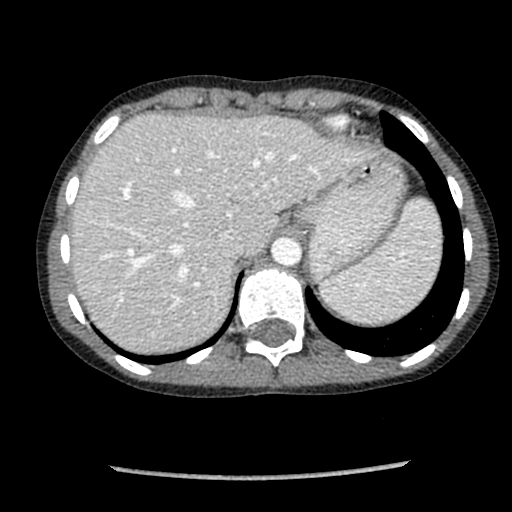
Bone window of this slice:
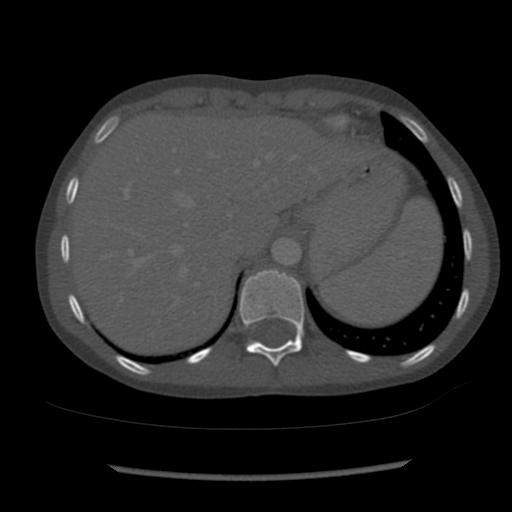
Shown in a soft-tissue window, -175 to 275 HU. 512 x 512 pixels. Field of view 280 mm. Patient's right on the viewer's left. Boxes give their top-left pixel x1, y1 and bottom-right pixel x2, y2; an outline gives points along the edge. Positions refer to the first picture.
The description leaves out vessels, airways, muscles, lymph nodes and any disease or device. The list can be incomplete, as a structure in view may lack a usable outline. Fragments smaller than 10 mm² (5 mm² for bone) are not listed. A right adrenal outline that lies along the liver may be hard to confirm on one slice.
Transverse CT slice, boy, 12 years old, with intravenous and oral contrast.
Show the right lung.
At x1=129 y1=355 x2=178 y2=363.
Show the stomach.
Outline [376, 158, 394, 160, 405, 175, 405, 192, 395, 223, 367, 253, 323, 279, 313, 279, 307, 259, 309, 231, 294, 219, 296, 210, 318, 199, 358, 166].
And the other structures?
- Liver: outline [141, 114, 292, 118, 323, 138, 372, 148, 379, 153, 328, 182, 307, 199, 277, 212, 278, 220, 263, 248, 234, 262, 229, 308, 221, 325, 212, 334, 177, 351, 144, 353, 118, 345, 92, 320, 74, 279, 70, 241, 74, 205, 91, 162, 123, 122]
- Vertebral canal: x1=257 y1=319 x2=289 y2=346
- Left lung: outline [384, 112, 401, 123, 423, 145, 439, 169, 457, 211, 463, 247, 461, 290, 447, 324, 422, 347, 396, 355, 365, 353, 334, 341, 318, 326, 306, 298, 309, 291, 330, 316, 344, 324, 365, 329, 385, 328, 418, 308, 438, 279, 446, 242, 442, 216, 418, 168, 386, 144, 380, 116]
- Heart: x1=316 y1=112 x2=372 y2=141
- Spleen: outline [417, 196, 433, 205, 441, 227, 439, 265, 431, 286, 412, 309, 386, 323, 369, 325, 339, 314, 322, 298, 319, 285, 379, 247, 394, 231, 405, 203]
- Bone: x1=60 y1=234 x2=70 y2=263; x1=65 y1=176 x2=79 y2=204; x1=68 y1=294 x2=85 y2=323; outline [113, 116, 117, 116, 118, 118, 117, 125, 102, 141, 96, 143, 94, 141, 94, 136, 97, 131, 109, 118]; x1=115 y1=355 x2=150 y2=375; x1=186 y1=348 x2=211 y2=364; outline [274, 268, 297, 280, 301, 288, 304, 309, 301, 348, 298, 351, 286, 353, 277, 365, 274, 365, 263, 354, 247, 351, 246, 345, 251, 340, 276, 348, 289, 339, 295, 338, 295, 326, 280, 317, 265, 317, 246, 327, 239, 311, 240, 295, 246, 279, 264, 269]; x1=346 y1=350 x2=370 y2=363; x1=400 y1=116 x2=428 y2=142; x1=401 y1=344 x2=435 y2=366; x1=448 y1=176 x2=462 y2=207; x1=455 y1=289 x2=469 y2=318; x1=464 y1=229 x2=472 y2=259
- Body surface (skin): outline [199, 74, 246, 80, 325, 75, 371, 82, 407, 100, 456, 150, 489, 206, 497, 235, 499, 269, 493, 299, 484, 318, 449, 361, 419, 379, 356, 393, 195, 398, 154, 393, 127, 385, 83, 361, 59, 338, 48, 321, 40, 298, 36, 238, 42, 210, 60, 164, 92, 118, 117, 95, 147, 82]